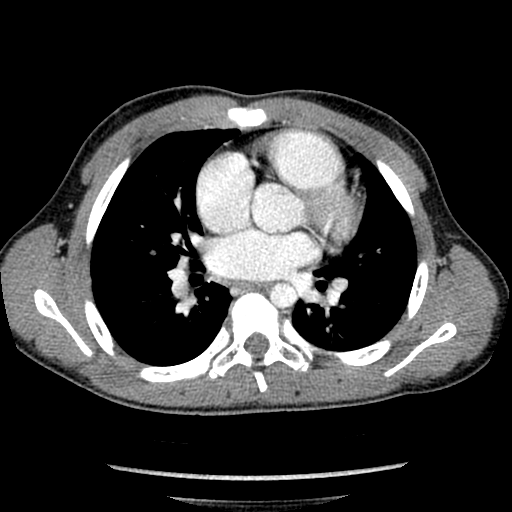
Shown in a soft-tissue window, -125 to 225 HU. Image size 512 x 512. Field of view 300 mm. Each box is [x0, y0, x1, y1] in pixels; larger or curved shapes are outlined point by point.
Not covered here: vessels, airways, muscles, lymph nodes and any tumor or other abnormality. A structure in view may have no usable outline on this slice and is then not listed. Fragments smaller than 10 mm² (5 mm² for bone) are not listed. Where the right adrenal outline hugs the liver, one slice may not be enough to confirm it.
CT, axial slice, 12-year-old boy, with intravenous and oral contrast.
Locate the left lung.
Outline 358,156 377,171 409,221 415,242 415,271 405,306 392,326 370,343 340,348 332,341 326,346 307,339 295,327 293,316 299,303 308,317 313,313 312,307 318,306 327,322 323,329 332,336 332,309 344,310 347,307 341,298 349,280 342,275 326,277 318,271 346,255 359,238 368,189 with a hole 360,251 367,254 360,259 362,265 358,266 355,259.
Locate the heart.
Outline 272,126 315,128 339,141 352,154 362,174 366,191 363,213 351,244 335,257 284,279 233,279 214,267 206,257 203,227 196,204 197,177 206,160 223,144 251,130.
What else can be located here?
- Spinal canal: outline 253,333 263,334 269,339 269,347 264,353 259,355 252,355 245,349 244,343 246,339
- Right lung: outline 198,130 233,130 235,134 221,142 203,160 195,176 193,200 200,231 187,221 190,214 183,210 181,185 171,199 182,229 170,231 168,243 183,252 177,252 177,261 165,271 170,281 166,295 173,302 173,312 190,324 191,313 194,309 200,310 200,291 204,285 213,283 225,288 229,303 217,332 201,352 178,363 148,363 129,353 119,343 100,312 92,286 94,240 122,179 145,150 169,134 with a hole 150,247 158,250 154,256 147,253
- Esophagus: [239, 282, 267, 289]
- Bones: outline 38,289 44,291 54,301 59,312 91,351 90,355 85,354 81,350 76,341 61,323 49,316 42,314 38,310 34,300 34,294; outline 87,302 90,302 94,306 109,332 112,342 112,354 108,353 102,348 90,329 85,313 85,305; outline 126,160 127,166 109,199 91,239 88,242 86,239 86,231 89,216 94,202 113,171; outline 222,329 224,329 228,334 227,342 210,358 208,367 204,372 193,377 182,378 169,382 152,382 142,377 141,372 145,368 176,366 193,360 203,353 213,343; outline 250,293 261,295 274,308 276,312 274,321 278,326 278,336 301,354 308,364 304,371 300,367 294,369 280,360 265,364 264,357 270,343 263,333 254,331 243,343 243,348 250,355 251,363 248,366 235,363 223,375 218,374 214,378 210,377 209,372 214,361 234,341 232,309 242,296; outline 232,108 244,108 246,110 260,109 265,114 265,119 257,125 241,126 228,116 228,111; [255, 372, 266, 391]; outline 286,321 291,324 291,326 297,332 298,335 308,344 308,346 311,349 309,351 311,354 311,358 299,345 296,343 292,343 284,334 283,329; outline 383,341 387,341 389,343 387,350 381,357 365,365 350,365 345,363 337,355 338,353 359,350; outline 379,161 386,165 403,184 410,197 413,208 412,213 408,211 396,197 379,169; outline 445,323 451,323 456,328 456,332 450,338 442,342 437,342 426,346 405,365 393,373 387,376 385,375 385,373 388,370 403,361 417,346 424,342; outline 422,263 426,265 428,274 426,289 420,306 417,311 410,317 408,308 410,293 412,290 412,286 418,267
- Skin surface: outline 191,84 249,94 286,89 325,91 369,104 402,124 425,150 455,219 492,260 509,286 509,300 485,364 468,378 449,387 364,405 240,415 175,415 114,403 29,358 14,338 1,300 1,244 49,200 85,139 110,113 143,94